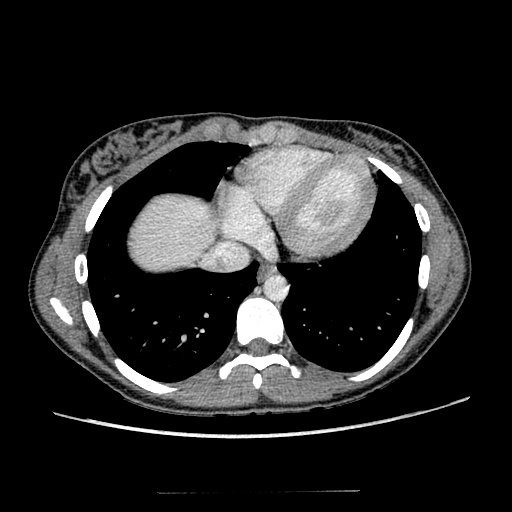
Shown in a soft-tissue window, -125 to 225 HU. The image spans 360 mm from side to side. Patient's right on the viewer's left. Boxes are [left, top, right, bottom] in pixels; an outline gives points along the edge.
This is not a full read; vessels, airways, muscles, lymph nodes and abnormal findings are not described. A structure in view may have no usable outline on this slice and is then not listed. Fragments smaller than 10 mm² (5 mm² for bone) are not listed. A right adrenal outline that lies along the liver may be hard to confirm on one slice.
Pediatric CT, axial slice, 16-year-old female, with intravenous and oral contrast.
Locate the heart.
Outline 278,144 358,153 375,171 377,193 366,224 350,245 331,257 307,263 278,263 262,257 253,247 242,242 219,238 216,196 223,179 246,153.
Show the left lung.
Outline 381,175 399,189 419,228 415,296 399,332 376,360 359,369 332,369 302,355 292,342 282,314 292,282 280,267 292,264 307,274 313,274 345,253 372,218.
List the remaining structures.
- Right breast: outline 196,113 221,115 202,121 156,147 107,178 76,207 58,216 59,199 66,175 76,158 95,140 134,122
- Right lung: outline 204,142 237,144 243,150 225,167 208,193 164,190 150,194 125,229 125,258 139,273 151,278 192,270 234,274 253,268 254,284 235,307 233,329 220,353 178,379 159,379 128,363 106,335 92,297 88,253 96,224 120,188 178,148 with a hole 195,325 206,330 199,338 194,336 with a hole 183,332 188,335 188,347 177,348 179,335
- Liver: outline 158,194 179,194 205,200 213,209 217,226 213,242 194,262 166,272 142,269 132,260 127,250 128,234 136,216
- Spinal canal: outline 260,337 263,338 270,345 270,350 263,355 258,356 248,351 248,345 253,339
- Esophagus: [258, 264, 274, 279]
- Left breast: outline 289,117 357,121 379,126 394,133 419,154 441,190 442,204 438,203 423,183 395,162 350,141 300,125
- Bones: outline 52,298 56,299 61,306 66,310 66,313 71,318 71,323 65,322 56,313 54,307 50,302; outline 79,255 83,255 86,260 87,276 83,282 79,282 75,276 74,263 75,259; outline 86,301 92,306 99,324 97,333 95,335 89,328 82,311 82,304; outline 108,187 111,189 111,193 95,223 89,230 87,230 85,228 85,222 89,211 101,193; outline 116,360 122,361 142,376 166,387 174,389 165,393 155,393 147,390 128,379 118,369 116,365; outline 242,353 252,357 280,354 287,361 288,365 285,366 280,363 272,363 260,370 252,365 242,363 233,366 226,377 223,379 220,376 220,369; outline 250,298 262,298 267,300 278,311 283,328 281,338 277,343 269,342 263,337 255,337 245,344 238,340 238,310 240,306; [253, 374, 261, 387]; [292, 367, 299, 377]; outline 409,320 412,321 410,333 405,343 397,354 379,371 368,378 362,380 352,379 359,374 372,368 386,354 394,344; outline 369,158 379,160 386,164 400,177 401,180 399,182 395,182 392,180 381,169 372,163 369,160; outline 416,204 422,206 428,215 429,228 426,231 420,227 418,222 414,207; outline 424,256 427,256 429,260 429,273 427,284 425,287 422,287 419,284 418,275 420,262
- Skin surface: outline 202,112 365,122 396,134 420,155 461,224 469,249 471,274 467,292 456,314 404,375 374,393 335,407 261,415 178,415 128,401 68,357 42,330 30,307 30,272 56,215 62,185 74,161 91,143 120,126 148,118